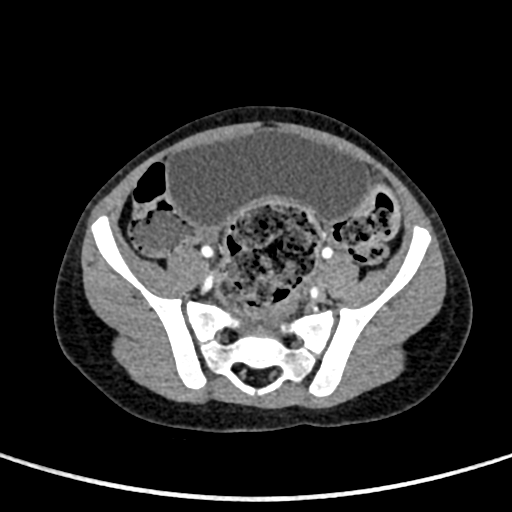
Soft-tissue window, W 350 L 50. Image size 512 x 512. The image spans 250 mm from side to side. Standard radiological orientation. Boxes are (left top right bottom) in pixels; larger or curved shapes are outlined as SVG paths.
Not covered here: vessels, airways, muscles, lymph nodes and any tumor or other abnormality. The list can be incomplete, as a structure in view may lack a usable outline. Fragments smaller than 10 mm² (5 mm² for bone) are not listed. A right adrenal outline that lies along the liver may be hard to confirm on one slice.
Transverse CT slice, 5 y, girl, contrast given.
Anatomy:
Large intestine: outline M156 160H161L164 164L165 189L171 205L189 223L217 230L218 240L215 243H188L162 257H149L135 248L128 235L132 190L143 171Z; outline M377 185L388 189L396 199L399 206V224L394 236L385 243L389 248L386 258L377 264L366 265L353 260L342 250L337 249L330 240L328 228L364 207Z. Urinary bladder at outline M261 128L292 131L328 142L357 156L369 174V192L364 203L335 221H326L299 203L277 198L255 201L217 227L201 226L185 218L168 193L166 168L169 157L187 146Z. The rectum is at outline M268 200L290 202L308 211L321 228L322 242L317 267L304 284L296 309L280 320L258 321L241 317L224 306L216 296L214 283L224 254L226 227L249 207Z. Bones: outline M102 216L107 218L119 254L132 275L151 294L163 299H179L181 301V314L193 344L199 369L205 379V383L201 387L192 388L184 383L176 367L167 332L156 311L141 291L115 270L100 252L91 227Z; outline M188 302L215 306L237 322L236 325H224L213 334L212 340L224 346H230L242 338L256 337L275 340L287 350H299L305 346L304 340L290 330L293 323L305 316L327 311L331 312L333 321L323 348L318 353L305 349L314 359L308 373L298 380L286 378L271 391L258 393L283 375L284 370L280 365L255 367L243 361H234L229 370L244 385L254 390L250 394L208 365L202 346L211 340L201 341L197 337L189 320Z; outline M415 226L425 229L430 236L417 269L362 328L334 389L323 396L313 394L310 386L337 329L340 310L366 306L384 292L405 260Z. The skin surface is at outline M251 105L303 108L347 124L375 143L401 167L441 219L469 285L471 325L465 346L445 379L427 398L403 413L382 421L339 428L298 427L253 434H210L171 429L144 421L121 409L71 364L60 347L54 325L56 280L74 228L92 197L123 166L173 130L214 112Z.